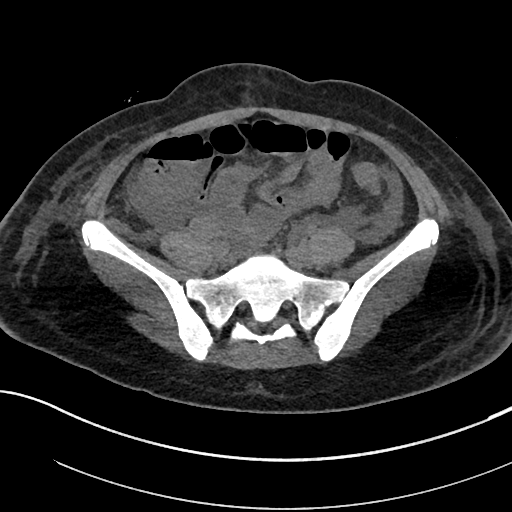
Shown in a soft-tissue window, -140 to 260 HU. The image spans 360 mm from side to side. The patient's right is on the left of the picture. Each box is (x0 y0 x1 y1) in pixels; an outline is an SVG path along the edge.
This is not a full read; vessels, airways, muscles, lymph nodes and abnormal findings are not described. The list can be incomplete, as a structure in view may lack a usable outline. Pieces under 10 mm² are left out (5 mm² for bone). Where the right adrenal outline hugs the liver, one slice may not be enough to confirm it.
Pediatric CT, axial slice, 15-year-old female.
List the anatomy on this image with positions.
Small intestine: outline M254 119L276 120L347 134L352 143L343 160L339 195L329 205L288 215L263 246L234 263L216 267L213 247L192 233L187 225L189 212L216 152L208 136L209 131L221 124Z with a hole M248 145L258 155L279 154L289 164L258 187V201L248 213L243 206L244 192L253 179L268 169L272 160L260 168L242 161L229 167L223 165L227 155L242 156Z with a hole M303 163L308 165L310 181L298 188H280L295 178Z
Large intestine: outline M185 132L203 133L213 146L214 153L207 172L190 194L178 199L158 197L150 192L141 180V167L145 154L154 142Z; (352 161 381 194)
Skeleton: outline M87 221H97L102 224L135 254L173 278L182 287L187 302L201 319L211 337V343L207 347L203 359L194 357L186 349L179 335L174 311L162 289L150 276L130 263L110 253L93 249L85 243L82 226Z; outline M425 219L437 224L435 243L431 242L428 247L410 254L372 285L355 313L347 338L328 360L320 357L315 338L326 319L339 307L340 301L324 305L319 319L307 329L300 323L298 307L290 299L285 298L274 316L266 321L256 319L248 300L242 299L218 327L209 319L202 302L187 294L186 282L189 279L213 280L256 256H272L289 269L310 278L340 280L347 283L349 291L359 278Z; outline M237 323L258 336L272 335L283 325L288 324L294 332V335L284 336L279 339H268L263 343H260L256 339L234 338L232 336V332L236 327Z
Outer skin contour: outline M234 62L272 66L305 80H344L366 86L414 114L471 167L511 219V344L508 349L480 369L448 385L392 401L332 413H247L195 407L129 389L1 331L0 220L40 167L69 140L103 118L130 104L160 98L197 72Z